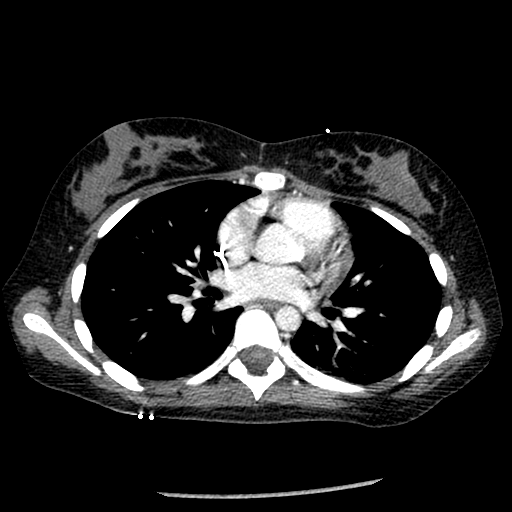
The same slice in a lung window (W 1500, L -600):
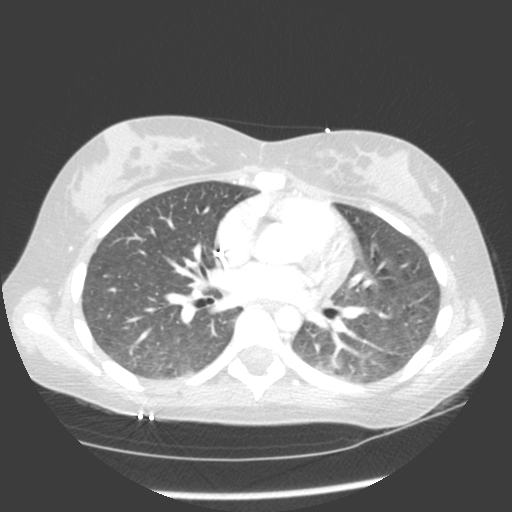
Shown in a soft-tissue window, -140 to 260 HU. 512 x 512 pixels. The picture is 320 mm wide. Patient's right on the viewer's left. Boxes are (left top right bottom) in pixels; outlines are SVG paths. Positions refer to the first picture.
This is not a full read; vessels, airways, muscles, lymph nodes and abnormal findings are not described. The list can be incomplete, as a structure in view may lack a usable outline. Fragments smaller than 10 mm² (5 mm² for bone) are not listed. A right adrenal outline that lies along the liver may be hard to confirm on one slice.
CT, axial slice, girl aged 12, with intravenous and oral contrast.
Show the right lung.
Outline M210 180L245 186L255 193L235 204L219 221L211 251L212 267L201 265L202 246L199 243L193 247V258L183 259L184 267L170 262L176 272L191 279L188 284L191 290L187 294L167 293L165 299L169 304L181 307L179 317L184 324L191 322L198 309L195 302L203 298L212 299L207 306L212 314L239 308L232 320L233 333L222 351L196 371L186 369L172 377L138 375L112 358L96 342L90 330L82 310L88 263L103 238L139 204L168 190Z with a hole M147 329L146 337L137 343L140 334Z; (206 289 217 296); area 80.2 cm².
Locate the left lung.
At (292 322 335 364); outline M338 204L370 212L410 238L424 252L439 286V307L426 339L401 367L371 381L365 379L364 372L354 374L353 369L348 373L342 372L338 358L342 349L365 357L346 344L340 335L343 333L358 340L346 322L369 310L363 305L337 304L333 296L340 289L356 287L357 292L360 286L366 288L375 282L366 269L350 274L361 256L360 249L350 225L336 208Z; area 49.6 cm².
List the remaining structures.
Vertebral canal: (240 345 274 372)
Heart: outline M266 193L317 200L329 207L341 222L346 260L333 288L315 303L301 306L275 298L244 296L233 290L218 271L215 244L222 221L242 202Z; area 46.9 cm²
Esophagus: (256 300 279 309)
Right breast: outline M122 122H129L137 132L145 135L194 136L210 146L217 158L211 168L202 171L161 168L107 203L94 218L85 220L77 214L70 200V180L81 166L102 150L104 132Z; area 27.1 cm²
Left breast: outline M338 144H356L379 154L406 148L409 163L432 174L445 187L448 195L446 211L436 218L414 217L392 201L329 178L316 166L314 156L320 148Z; area 22.3 cm²
Bone: outline M27 313H34L43 318L65 342L83 358L96 367L99 370V374H95L74 359L53 338L44 333L31 330L24 323L23 320L24 315Z; (71 263 85 301); outline M76 320H81L86 325L91 336L92 351L87 350L82 345L77 336L74 327V322Z; outline M136 199V203L106 233L99 237L98 231L102 224L123 205Z; outline M106 361H110L117 364L133 375L137 383L142 387V389L139 391L128 389L111 378L106 373L102 365Z; outline M249 309L264 311L274 323L280 342L304 363L327 376L362 389L354 392H337L314 385L290 367L278 352L257 343L238 350L226 364L207 379L197 384L187 383L189 379L213 364L228 347L232 346L238 319Z; outline M275 356L283 364L284 373L272 382L262 392L258 399L254 397L253 392L240 379L233 376L228 371L229 365L235 359H238L243 364L247 371L246 372L249 375L264 376L268 373L267 369Z; (254 172 284 191); outline M373 207L383 210L400 220L409 229L410 232L404 233L396 228L384 218L374 212L372 210Z; outline M426 345L432 348L430 358L415 373L408 378L400 381L399 380L403 375V372L410 360Z; outline M471 330H477L479 333L475 340L465 349L451 355L429 371H426V367L438 357L457 337Z; outline M433 253L439 256L446 269L447 279L445 284L441 283L438 280L430 263L429 258L430 255Z; (436 306 452 336)
Body surface (skin): outline M159 116L204 120L268 142L325 132H370L401 140L425 154L448 176L464 198L489 259L501 309V324L484 367L465 385L419 417L387 427L343 421L257 424L146 417L115 411L37 381L28 371L14 339L2 299V288L26 249L54 182L72 158L95 137L117 124Z